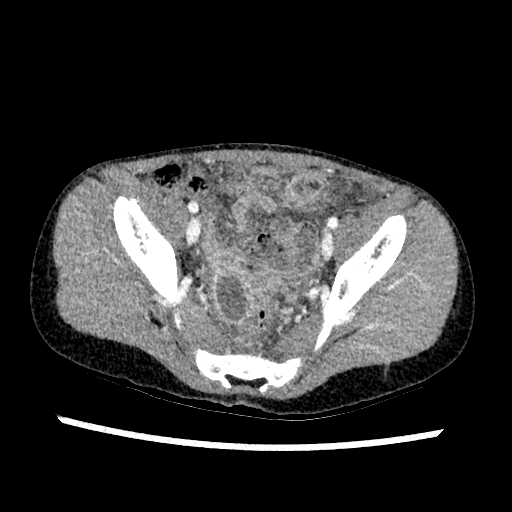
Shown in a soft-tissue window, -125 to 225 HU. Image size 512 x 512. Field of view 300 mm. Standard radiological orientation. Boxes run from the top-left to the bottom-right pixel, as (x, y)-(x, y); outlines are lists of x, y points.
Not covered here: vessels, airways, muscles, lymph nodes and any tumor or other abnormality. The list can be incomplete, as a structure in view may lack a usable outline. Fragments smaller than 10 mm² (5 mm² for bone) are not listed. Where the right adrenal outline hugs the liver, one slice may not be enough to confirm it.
Axial CT image, boy aged 10, with intravenous contrast.
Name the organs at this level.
Small intestine, large intestine and rectum.
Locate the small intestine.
Outline (209, 212) (215, 218) (217, 241) (240, 250) (247, 249) (274, 217) (288, 216) (296, 222) (310, 221) (318, 231) (315, 262) (302, 275) (281, 278) (274, 293) (256, 291) (252, 298) (252, 312) (240, 322) (227, 322) (214, 308) (210, 269) (202, 250) (202, 235); outline (236, 179) (246, 179) (252, 181) (263, 194) (273, 199) (277, 203) (277, 208) (273, 212) (268, 212) (254, 206) (250, 207) (245, 214) (249, 228) (244, 232) (239, 229) (231, 211) (231, 207) (237, 197) (235, 195) (225, 194) (218, 189) (218, 186) (221, 183); outline (300, 173) (308, 173) (321, 176) (324, 179) (324, 186) (319, 195) (312, 202) (300, 207) (292, 207) (286, 204) (284, 201) (283, 193) (288, 182) (295, 175); about 34.2 cm² on this slice.
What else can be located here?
- Large intestine: outline (168, 163) (179, 164) (186, 171) (196, 170) (201, 172) (208, 178) (211, 184) (211, 188) (207, 192) (197, 195) (185, 190) (163, 191) (157, 188) (150, 181) (149, 173) (152, 169); (255, 292)-(270, 307); about 5.6 cm² on this slice
- Rectum: (255, 308)-(267, 331)
- Skeleton: outline (120, 196) (128, 200) (132, 198) (136, 200) (148, 221) (174, 251) (177, 272) (176, 290) (167, 298) (154, 288) (128, 255) (118, 237) (113, 208); outline (198, 350) (220, 356) (243, 355) (259, 357) (277, 364) (297, 358) (300, 364) (295, 374) (283, 385) (273, 386) (269, 384) (263, 392) (259, 389) (268, 383) (265, 377) (244, 379) (226, 373) (223, 376) (230, 385) (227, 388) (219, 380) (210, 379) (201, 372) (196, 363); outline (395, 215) (402, 216) (406, 224) (404, 241) (397, 257) (387, 271) (341, 315) (338, 322) (331, 327) (325, 340) (316, 348) (324, 323) (323, 313) (337, 271) (371, 239) (389, 217)
- Outer skin contour: outline (224, 142) (286, 144) (328, 152) (407, 180) (430, 194) (455, 224) (473, 277) (473, 322) (457, 357) (426, 381) (389, 395) (325, 413) (286, 416) (182, 399) (97, 373) (57, 354) (45, 342) (34, 322) (30, 305) (30, 276) (38, 238) (59, 194) (80, 173) (106, 160)